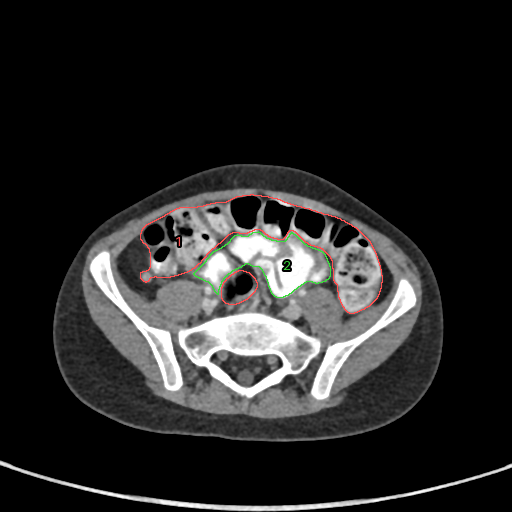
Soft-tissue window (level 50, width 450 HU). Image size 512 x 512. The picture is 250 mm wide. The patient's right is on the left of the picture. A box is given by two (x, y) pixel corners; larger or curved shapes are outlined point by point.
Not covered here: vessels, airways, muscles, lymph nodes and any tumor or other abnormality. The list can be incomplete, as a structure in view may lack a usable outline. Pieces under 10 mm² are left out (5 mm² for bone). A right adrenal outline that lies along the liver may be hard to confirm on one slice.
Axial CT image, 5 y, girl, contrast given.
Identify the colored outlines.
1: large intestine
2: small intestine
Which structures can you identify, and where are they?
- Large intestine: outline (250, 194) (277, 198) (335, 216) (356, 227) (370, 241) (380, 265) (382, 282) (377, 298) (364, 309) (347, 312) (338, 297) (330, 257) (292, 230) (283, 239) (270, 237) (259, 229) (247, 233) (233, 232) (187, 272) (170, 277) (155, 276) (146, 282) (140, 278) (140, 272) (150, 266) (149, 249) (140, 239) (146, 224) (179, 207) (225, 202); outline (238, 270) (249, 272) (255, 278) (257, 282) (257, 287) (255, 291) (247, 299) (236, 304) (225, 303) (221, 298) (222, 284) (226, 278)
- Small intestine: outline (258, 231) (277, 241) (284, 241) (292, 232) (308, 246) (322, 251) (330, 266) (329, 278) (318, 283) (307, 281) (288, 295) (276, 297) (271, 293) (266, 277) (258, 266) (246, 263) (233, 270) (221, 282) (218, 294) (207, 281) (193, 274) (213, 251) (226, 244) (234, 235) (247, 236)
- Bones: outline (102, 252) (107, 253) (109, 256) (109, 265) (113, 280) (128, 307) (150, 327) (164, 330) (169, 334) (181, 376) (181, 384) (177, 389) (172, 390) (166, 387) (162, 372) (148, 339) (96, 282) (90, 270) (90, 265) (94, 258); outline (244, 315) (266, 316) (285, 322) (306, 336) (316, 338) (319, 349) (300, 372) (288, 373) (278, 382) (251, 396) (239, 393) (214, 377) (205, 366) (193, 362) (180, 344) (178, 334) (216, 318) with a hole (219, 349) (246, 355) (275, 353) (282, 358) (283, 364) (254, 386) (244, 388) (210, 361) (210, 356); outline (403, 280) (405, 280) (413, 290) (415, 295) (413, 305) (359, 343) (349, 353) (337, 371) (327, 396) (322, 399) (316, 398) (312, 393) (312, 387) (327, 349) (334, 344) (356, 338) (371, 328) (386, 312) (396, 294) (400, 282)
- Skin surface: outline (230, 164) (279, 165) (319, 176) (378, 213) (422, 252) (439, 289) (443, 343) (439, 365) (428, 389) (401, 417) (366, 433) (325, 441) (270, 443) (166, 435) (113, 421) (86, 406) (66, 385) (54, 353) (53, 316) (64, 276) (82, 244) (106, 220) (150, 194) (192, 174)